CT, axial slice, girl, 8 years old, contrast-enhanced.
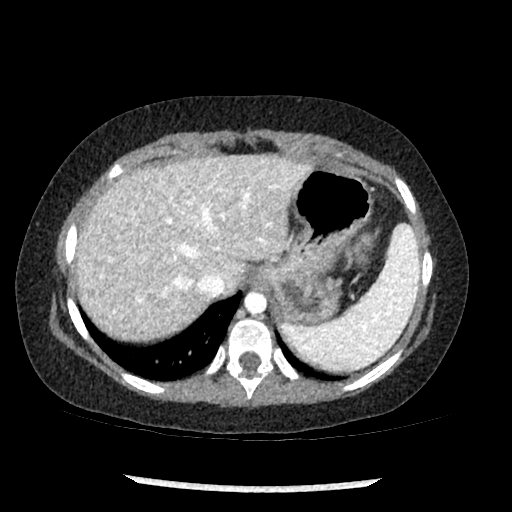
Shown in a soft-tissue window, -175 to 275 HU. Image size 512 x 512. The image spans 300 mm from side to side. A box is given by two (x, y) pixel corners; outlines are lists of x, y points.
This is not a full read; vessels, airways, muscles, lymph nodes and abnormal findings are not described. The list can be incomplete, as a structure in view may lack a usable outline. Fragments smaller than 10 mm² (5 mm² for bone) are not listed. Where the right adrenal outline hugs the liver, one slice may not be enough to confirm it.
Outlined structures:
Liver at outline (244, 153) (275, 153) (314, 164) (291, 193) (288, 236) (281, 252) (270, 258) (248, 261) (235, 291) (215, 298) (190, 323) (167, 337) (154, 341) (123, 341) (102, 331) (82, 307) (75, 281) (80, 235) (98, 197) (119, 178) (140, 168). Right lung at outline (237, 294) (240, 296) (239, 302) (215, 354) (202, 367) (191, 371) (184, 370) (172, 379) (146, 377) (127, 369) (98, 344) (90, 330) (91, 326) (108, 344) (123, 350) (150, 348) (179, 336) (213, 304). The esophagus is at (246, 265)-(271, 291). Stomach: outline (316, 168) (336, 169) (363, 180) (371, 191) (372, 210) (367, 222) (346, 242) (325, 278) (328, 290) (339, 289) (338, 311) (324, 321) (297, 324) (283, 319) (277, 312) (272, 297) (271, 261) (284, 251) (294, 225) (291, 209) (294, 190) (300, 180). Spleen: outline (400, 222) (406, 222) (413, 228) (419, 254) (415, 303) (401, 333) (381, 356) (358, 370) (335, 372) (312, 365) (295, 351) (279, 325) (283, 322) (318, 325) (343, 314) (381, 273) (392, 232). Left lung at (286, 353)-(298, 365). The pancreas is at (327, 276)-(341, 289). Large intestine at (345, 230)-(378, 270). The bones are at (65, 225)-(77, 262); outline (69, 299) (74, 303) (77, 308) (87, 332) (86, 338) (77, 330) (72, 321) (68, 309); (109, 164)-(122, 178); outline (123, 374) (128, 374) (145, 380) (163, 388) (163, 391) (159, 393) (152, 393) (138, 389) (128, 383) (124, 379) (122, 375); (207, 347)-(224, 373); outline (246, 319) (262, 323) (269, 332) (271, 340) (271, 356) (269, 361) (272, 366) (255, 387) (249, 398) (240, 381) (233, 376) (227, 368) (230, 361) (228, 350) (231, 332) (238, 322) with a hole (246, 350) (256, 352) (261, 358) (261, 363) (257, 369) (262, 374) (260, 378) (255, 377) (249, 380) (237, 376) (242, 370) (238, 363) (238, 358); outline (278, 348) (283, 357) (297, 375) (296, 378) (291, 379) (285, 375) (280, 369) (274, 359) (274, 351); outline (398, 352) (398, 358) (394, 363) (374, 380) (368, 382) (361, 387) (357, 387) (354, 389) (344, 389) (345, 386) (358, 380); outline (397, 179) (400, 180) (409, 190) (415, 206) (414, 212) (412, 212) (406, 205) (396, 184); (421, 253)-(432, 285). Skin surface at outline (264, 94) (325, 98) (360, 108) (396, 128) (425, 161) (457, 222) (468, 265) (463, 312) (438, 366) (427, 381) (395, 409) (375, 417) (304, 433) (220, 435) (163, 429) (92, 413) (67, 403) (35, 371) (24, 346) (16, 305) (16, 269) (20, 250) (34, 211) (51, 179) (90, 133) (134, 108) (190, 96).